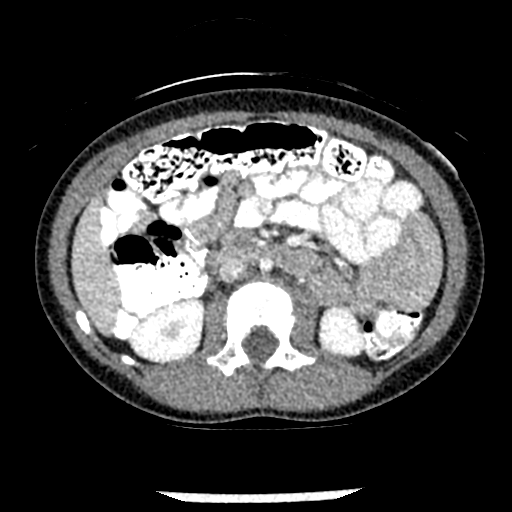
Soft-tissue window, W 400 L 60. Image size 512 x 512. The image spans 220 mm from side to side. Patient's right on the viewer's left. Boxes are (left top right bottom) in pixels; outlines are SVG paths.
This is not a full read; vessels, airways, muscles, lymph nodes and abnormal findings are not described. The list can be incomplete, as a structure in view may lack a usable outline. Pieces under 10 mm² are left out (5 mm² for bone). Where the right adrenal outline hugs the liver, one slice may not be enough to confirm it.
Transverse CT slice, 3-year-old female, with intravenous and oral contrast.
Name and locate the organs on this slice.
[{"structure": "liver", "location": ["outline M100 193L99 240L115 274L119 290L115 325L107 336L98 331L85 313L76 296L70 269L71 245L76 225L88 203Z"], "area": "7.8 cm²"},
{"structure": "small intestine", "location": ["outline M301 167L312 168L349 183L365 178L372 184L387 186L399 179H407L421 190L424 197L421 210L434 222L443 250L439 286L425 308L383 302L360 320L345 305H320L312 291L288 272L298 248H310L324 254L348 281L356 279L358 269L318 237L278 225H261L250 239H237L224 245H205L148 234L137 228L127 229L102 246L101 205L105 187L116 174L145 201L160 205L198 190L206 175L218 176L235 171L243 181L254 175L278 174Z"], "area": "49.9 cm²"},
{"structure": "large intestine", "location": ["outline M128 231L209 249L205 255L207 282L203 294L151 311L133 325L123 341L113 334L121 303L120 285L104 249Z", "outline M265 119L294 121L321 128L362 147L371 156L381 154L391 162L395 177L386 184L373 182L365 176L349 181L311 166H297L241 179L235 169H230L218 174H204L197 189L152 203L119 174L139 151L164 138L216 124Z", "outline M383 304L406 310L420 309L424 311V314L415 338L404 350L386 361L375 362L366 353V339L362 329V322L371 311Z"], "area": "40.8 cm²"},
{"structure": "right kidney", "location": ["outline M194 298L203 302L204 319L201 339L193 352L173 361L154 363L133 351L129 343V335L142 319L163 307Z"], "area": "6.7 cm²"},
{"structure": "duodenum", "location": ["outline M236 242H251L265 247L275 244H283L292 250L291 262L287 268L279 269L267 256L261 258L255 264L243 258H231L226 261L214 275H211L207 267V255L212 250L220 251Z"], "area": "3.0 cm²"},
{"structure": "left kidney", "location": ["(319 306 364 357)"], "area": "3.5 cm²"},
{"structure": "bones", "location": ["(76 311 89 332)", "outline M252 282H268L289 295L291 314L295 319L289 334V343L301 354L313 358V362L292 370L281 366L266 367V362L280 342L263 324L253 325L242 339L241 347L248 362L236 367L230 375L208 362V358L216 355L225 346L228 338V300L234 292Z"]},
{"structure": "skin surface", "location": ["outline M243 86H279L330 94L359 102L394 118L446 157L460 177L477 214L483 241V284L475 313L462 339L450 356L422 382L398 397L356 415L329 421L246 419L211 424L180 422L153 415L114 396L79 365L55 332L40 301L34 261L39 221L54 186L78 154L108 128L144 108L197 92Z"]}]